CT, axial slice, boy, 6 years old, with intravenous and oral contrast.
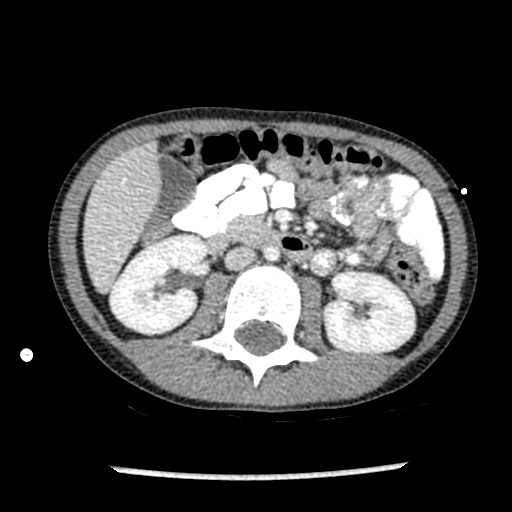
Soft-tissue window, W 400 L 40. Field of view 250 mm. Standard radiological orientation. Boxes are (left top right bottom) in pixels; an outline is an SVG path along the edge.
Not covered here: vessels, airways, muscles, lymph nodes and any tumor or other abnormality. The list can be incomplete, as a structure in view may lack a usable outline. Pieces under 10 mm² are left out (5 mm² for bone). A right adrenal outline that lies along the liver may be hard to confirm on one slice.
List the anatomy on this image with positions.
The liver is at outline M150 142L158 145L159 199L119 266L110 290L102 293L91 279L84 253L83 229L90 196L99 176L113 160Z. Right kidney: outline M181 234L200 238L205 246V255L193 267L175 272L167 284L171 288L181 285L193 288L199 297L194 314L184 324L164 333L151 334L129 328L112 309L114 284L143 249Z. The gallbladder is at outline M160 154H165L178 161L193 174L196 181L197 189L193 200L183 209L171 214L158 209L163 193V174L158 160V156Z. Small bowel at outline M244 163L306 174L408 169L424 185L437 210L444 248L440 279L433 280L419 255L400 242H394L379 263L345 265L330 273H313L298 259L316 255L321 249L320 241L307 231L279 228L263 213L233 217L211 236L176 225L173 217L195 201L203 178L227 166Z. Large bowel: outline M252 127L274 128L310 137L355 140L382 152L389 165L380 169L324 170L248 160L199 168L184 161L176 152V144L187 137Z; outline M394 243L402 244L413 250L423 263L433 288L432 297L427 304L421 305L418 303L389 273L386 267V257Z. The pancreas is at outline M250 214L264 215L268 219L273 233L269 241L258 247L249 245L241 241L232 240L226 228L227 225L236 218Z. Vertebral canal: outline M252 324L275 327L280 334V344L275 349L262 355H255L249 353L242 346L240 341V332L244 327Z. Left kidney: outline M342 271L382 276L405 294L415 314V326L399 347L388 351L358 352L335 347L329 340L324 329L323 312L324 307L335 298L331 279Z. Bone at outline M262 266H272L285 272L295 283L299 294V314L291 339L296 346L313 354L315 359H293L285 364L270 366L254 384L253 373L246 363L239 359H228L220 351L193 342L211 338L223 330V316L228 303L226 297L230 296L231 289L243 273Z with a hole M252 318L262 321L268 319L279 324L288 336L287 343L264 356L246 351L233 334L242 322Z. Body surface (skin): outline M198 106L315 111L352 118L407 138L427 151L448 172L465 199L473 224L477 277L473 297L461 325L446 348L421 375L392 393L342 409L297 413L215 411L183 407L151 395L121 378L91 351L68 317L50 271L48 230L60 187L84 151L116 126L155 112Z.